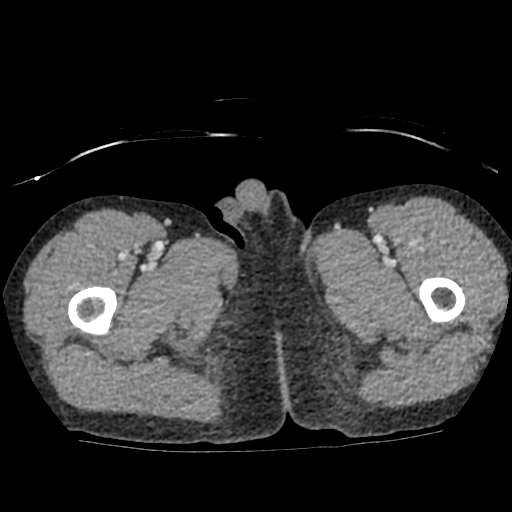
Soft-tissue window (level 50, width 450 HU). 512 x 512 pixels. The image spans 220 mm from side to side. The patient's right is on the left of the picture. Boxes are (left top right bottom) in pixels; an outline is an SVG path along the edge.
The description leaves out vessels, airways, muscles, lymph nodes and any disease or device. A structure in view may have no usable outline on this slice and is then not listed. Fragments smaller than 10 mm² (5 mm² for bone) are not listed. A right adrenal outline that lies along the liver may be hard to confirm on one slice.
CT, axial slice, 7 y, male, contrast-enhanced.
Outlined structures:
| Label | Position |
|---|---|
| Gonad (testis) | (221 199 242 219) |
| Skeleton | (68 286 116 334); (419 277 464 322) |
| Outer skin contour | outline M249 181L275 189L305 215L353 194L407 184L439 185L470 197L510 232V304L481 375L450 417L424 429L374 437H353L289 426L246 443L172 445L97 437L70 427L56 414L26 367L1 300L2 287L33 235L63 208L91 197L132 196L211 212L235 188Z |